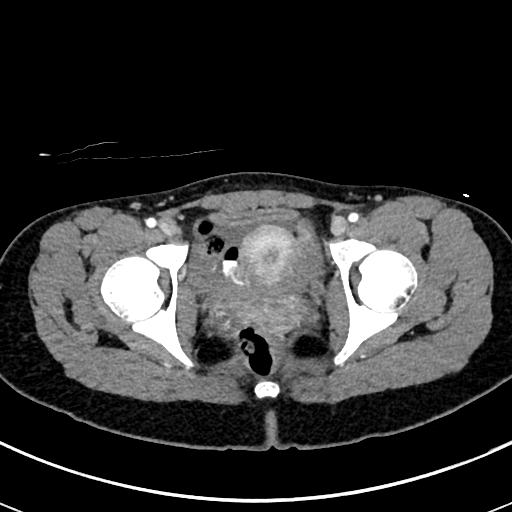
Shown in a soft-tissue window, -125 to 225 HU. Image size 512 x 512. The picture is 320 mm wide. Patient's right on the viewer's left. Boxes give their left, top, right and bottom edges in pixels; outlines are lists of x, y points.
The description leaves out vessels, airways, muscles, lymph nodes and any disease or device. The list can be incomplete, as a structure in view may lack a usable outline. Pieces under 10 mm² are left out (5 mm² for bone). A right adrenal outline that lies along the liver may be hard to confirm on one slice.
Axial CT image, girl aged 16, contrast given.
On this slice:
Right femoral head: outline (129, 256) (140, 256) (159, 269) (160, 273) (156, 281) (164, 294) (161, 305) (151, 316) (136, 321) (124, 320) (113, 313) (100, 296) (100, 285) (109, 267) (116, 261). The gonad (ovary) is at left=187, top=270, right=220, bottom=290. Small intestine: outline (200, 217) (206, 218) (214, 224) (226, 242) (237, 244) (239, 246) (236, 280) (240, 283) (229, 283) (200, 251) (193, 236) (194, 223) (196, 219). Urinary bladder: left=208, top=209, right=299, bottom=226. The uterus and cervix are at outline (262, 224) (285, 228) (291, 233) (294, 242) (297, 325) (280, 336) (254, 322) (238, 327) (234, 325) (225, 301) (234, 285) (245, 283) (238, 279) (242, 239). The rectum is at left=237, top=324, right=285, bottom=379. Large intestine: left=295, top=217, right=317, bottom=243. Left femoral head at outline (383, 249) (394, 250) (405, 255) (411, 260) (417, 273) (418, 286) (415, 294) (408, 305) (399, 312) (378, 312) (365, 305) (358, 295) (357, 287) (361, 279) (360, 263) (369, 255). Other bones at outline (166, 244) (187, 246) (185, 259) (176, 274) (177, 291) (174, 320) (180, 347) (191, 362) (190, 366) (179, 360) (159, 342) (132, 328) (135, 322) (151, 317) (164, 301) (165, 294) (157, 281) (161, 271) (149, 260) (146, 252) (152, 247); left=255, top=382, right=278, bottom=397; outline (350, 239) (370, 243) (376, 250) (366, 256) (358, 265) (360, 279) (356, 291) (360, 301) (378, 313) (395, 313) (397, 316) (392, 323) (366, 338) (341, 363) (337, 364) (334, 360) (345, 345) (349, 331) (349, 310) (340, 270) (332, 257) (330, 244). The skin surface is at outline (235, 172) (276, 172) (336, 184) (414, 188) (466, 202) (490, 216) (511, 237) (510, 381) (441, 419) (397, 435) (325, 449) (281, 449) (255, 453) (180, 449) (120, 437) (34, 403) (1, 381) (0, 256) (20, 232) (41, 216) (67, 206) (158, 192).